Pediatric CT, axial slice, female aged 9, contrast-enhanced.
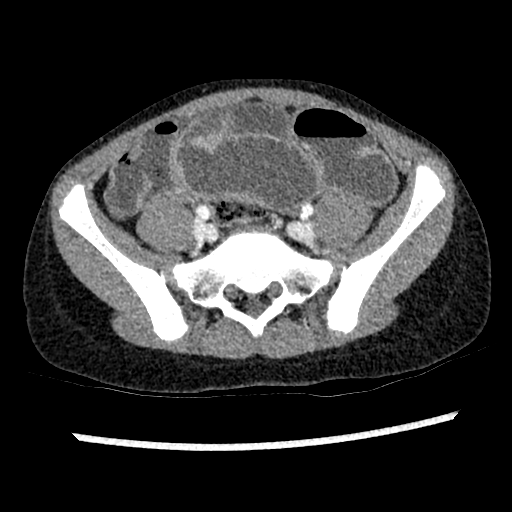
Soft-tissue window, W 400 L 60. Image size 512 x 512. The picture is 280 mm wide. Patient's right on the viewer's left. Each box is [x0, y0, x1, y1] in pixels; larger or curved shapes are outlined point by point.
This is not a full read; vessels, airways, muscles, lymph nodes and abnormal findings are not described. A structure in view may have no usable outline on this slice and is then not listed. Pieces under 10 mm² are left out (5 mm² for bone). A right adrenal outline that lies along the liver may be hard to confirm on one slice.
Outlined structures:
The small intestine is at outline 312,105 341,110 369,130 397,174 397,190 391,201 370,206 341,190 329,189 298,209 274,211 261,200 246,195 196,196 165,192 148,198 135,215 120,213 104,201 111,166 141,132 159,122 172,118 186,120 226,109 226,126 234,134 262,134 293,142 294,112. Large intestine at [107, 210, 125, 220]; outline 225,196 237,196 255,200 263,204 267,208 268,212 264,218 256,222 221,226 215,221 211,210 200,201 202,198 220,198. Urinary bladder at outline 240,99 264,101 277,104 286,109 292,118 292,139 288,140 276,135 260,132 235,132 232,130 228,124 228,112 231,105 236,100. Bones: outline 76,184 83,186 90,213 104,237 133,262 150,268 159,275 163,274 165,285 179,306 187,325 186,331 180,337 169,341 162,339 153,330 143,302 117,268 60,217 59,210 63,200; outline 254,232 276,236 293,251 311,259 326,260 333,268 326,284 300,303 287,303 256,336 242,323 226,316 219,307 203,306 193,301 178,286 172,271 177,264 205,257 232,235 with a hole 271,281 278,281 283,291 256,319 235,310 222,295 222,290 229,283 254,293; outline 419,165 425,165 433,171 445,195 383,264 360,304 354,327 346,333 331,329 327,318 328,302 338,288 343,268 347,269 353,262 374,252 395,233 411,202 416,169. Skin surface at outline 246,78 296,79 333,86 421,135 446,156 477,210 491,264 489,313 482,330 469,345 433,365 391,377 334,380 305,387 254,387 188,394 136,391 95,382 58,369 39,353 26,321 23,271 36,216 59,170 90,143 171,94 207,82.